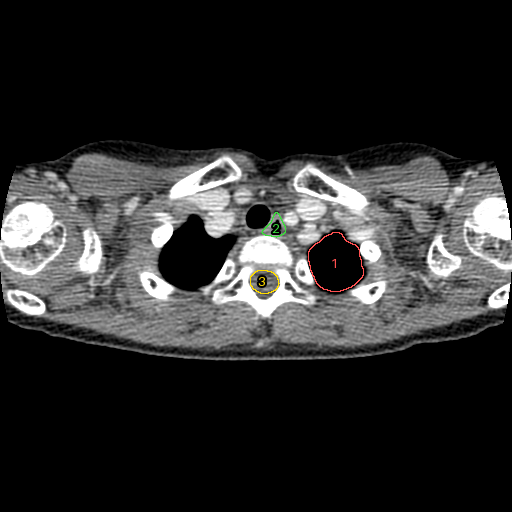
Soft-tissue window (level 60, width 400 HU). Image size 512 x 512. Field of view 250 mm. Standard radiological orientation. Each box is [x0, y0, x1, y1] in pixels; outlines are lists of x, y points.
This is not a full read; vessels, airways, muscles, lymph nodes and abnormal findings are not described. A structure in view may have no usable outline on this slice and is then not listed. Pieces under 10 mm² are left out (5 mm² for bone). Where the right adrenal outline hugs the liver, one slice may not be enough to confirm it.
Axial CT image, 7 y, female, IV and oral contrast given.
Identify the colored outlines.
1: left lung
2: esophagus
3: spinal canal
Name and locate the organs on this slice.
Spinal canal: [250, 270, 279, 293]
Right lung: outline 190,216 200,218 205,231 210,236 218,238 230,235 234,238 234,242 214,279 205,285 188,290 176,287 164,278 159,269 159,256 173,233
Left lung: outline 332,232 341,233 347,241 358,247 363,268 362,277 351,287 340,291 330,291 320,287 312,275 308,261 309,249 324,236
Esophagus: [261, 212, 285, 237]
Bones: outline 26,202 45,205 63,224 61,250 31,275 14,270 1,262 0,256 5,219 14,208; [8, 290, 44, 313]; [79, 230, 101, 272]; [141, 272, 169, 299]; [152, 225, 172, 246]; outline 222,158 231,159 238,167 240,174 236,179 205,189 194,195 186,195 182,197 172,196 172,189 177,182; outline 228,260 231,260 238,270 245,266 251,269 248,283 260,299 264,300 268,298 278,288 280,281 277,272 284,268 298,287 304,292 309,293 313,300 309,304 298,301 287,301 278,305 267,315 257,312 243,300 216,303 213,299 214,293 221,288 227,287 233,280 232,277 223,280 217,278 225,262; [240, 236, 291, 265]; outline 308,166 356,190 363,196 365,200 364,202 359,206 344,205 341,203 326,201 319,197 298,191 294,185 294,180 299,172; [296, 260, 311, 282]; [354, 282, 384, 303]; [360, 241, 380, 261]; [428, 238, 460, 275]; outline 486,198 501,199 505,204 507,218 510,221 511,264 510,269 507,270 498,267 480,253 468,250 464,245 465,220 476,206; [489, 286, 508, 307]
Skin surface: outline 103,140 132,140 184,149 233,147 266,157 341,153 377,144 413,142 456,156 482,160 496,172 510,207 510,303 494,325 469,337 348,359 215,361 170,358 81,343 24,328 12,320 1,302 1,208 12,180 17,171 27,164 52,159